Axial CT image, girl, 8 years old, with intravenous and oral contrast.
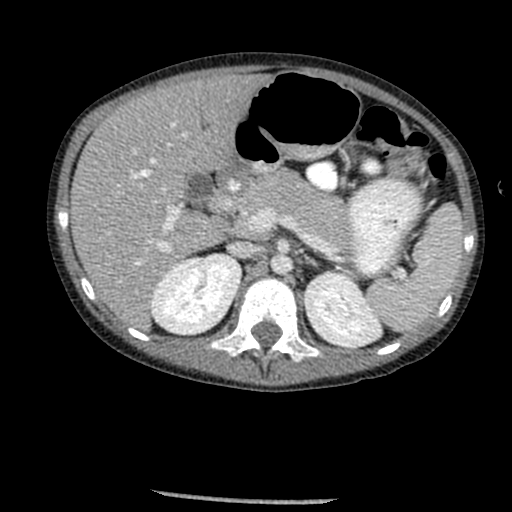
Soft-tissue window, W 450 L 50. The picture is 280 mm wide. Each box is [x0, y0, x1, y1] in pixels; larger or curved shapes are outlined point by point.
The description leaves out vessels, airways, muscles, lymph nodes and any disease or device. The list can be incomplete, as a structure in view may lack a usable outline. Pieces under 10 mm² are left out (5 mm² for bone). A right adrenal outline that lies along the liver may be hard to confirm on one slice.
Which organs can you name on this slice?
Liver, right kidney, gallbladder, duodenum, pancreas, stomach, spinal canal, small intestine, left adrenal gland, left kidney, large intestine and spleen.
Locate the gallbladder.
At [187, 172, 214, 205]; 2.4 cm².
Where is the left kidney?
Outline 326,272 344,274 358,286 381,324 382,334 378,338 362,346 340,346 327,341 316,332 306,313 304,295 309,283; 12.7 cm².
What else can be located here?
Liver: outline 230,73 269,73 271,76 257,89 235,123 235,154 231,161 216,169 190,170 185,177 189,198 227,236 176,258 166,267 149,297 150,331 141,331 110,309 77,255 72,238 70,206 78,162 98,125 122,104 160,88; 82.9 cm²
Right kidney: outline 212,253 231,256 241,267 241,279 227,310 214,325 203,331 189,334 167,331 157,322 151,310 152,295 160,278 178,261 191,256 205,257; 16.6 cm²
Duodenum: outline 243,120 250,123 274,146 281,156 281,163 275,168 257,173 249,182 237,210 232,214 222,215 215,211 214,200 220,174 236,157 236,131 239,123; 9.0 cm²
Pancreas: outline 274,171 293,172 312,189 344,202 347,207 346,246 336,245 323,239 300,222 276,209 259,206 251,213 247,211 244,202 254,179; 12.5 cm²
Stomach: outline 283,71 323,76 356,93 362,106 355,134 339,148 317,159 291,159 284,155 247,115 256,94 276,73; outline 386,175 412,181 421,193 423,204 407,241 394,261 380,274 364,277 356,271 351,260 352,195 367,182; 39.2 cm²
Spinal canal: [251, 322, 281, 345]
Small intestine: outline 351,147 362,148 371,153 380,162 382,166 381,172 374,176 368,176 358,172 351,181 342,188 330,193 316,188 305,177 304,170 311,164 315,162 328,162 343,150; 6.3 cm²
Left adrenal gland: [304, 254, 319, 268]
Large intestine: outline 373,103 389,106 414,121 438,143 448,167 447,181 439,198 432,197 409,177 393,176 379,151 360,140 360,118 366,107; 14.3 cm²
Spleen: outline 451,201 457,206 462,221 459,269 445,294 421,323 406,331 394,330 371,306 367,298 368,288 387,278 404,280 414,272 418,265 413,251 429,218 439,207; 18.5 cm²
Bones: [58, 212, 67, 226]; [82, 278, 94, 298]; [129, 328, 148, 340]; outline 267,279 282,282 292,293 298,337 308,346 315,348 319,352 317,355 304,355 295,360 289,353 273,349 282,335 282,329 273,318 267,315 250,329 250,333 258,343 257,348 248,348 232,355 225,349 211,346 212,342 229,336 237,327 248,289 259,281; [378, 343, 399, 354]; [439, 296, 451, 315]; [464, 236, 473, 249]
Skin surface: outline 233,52 302,54 365,70 418,100 465,150 481,192 483,257 475,287 461,317 448,336 426,356 386,375 347,385 285,392 250,391 181,378 134,361 101,340 74,308 56,270 46,225 52,166 68,128 94,101 136,78 179,62